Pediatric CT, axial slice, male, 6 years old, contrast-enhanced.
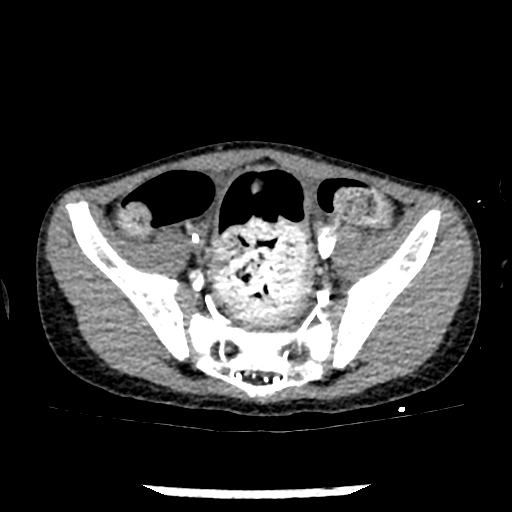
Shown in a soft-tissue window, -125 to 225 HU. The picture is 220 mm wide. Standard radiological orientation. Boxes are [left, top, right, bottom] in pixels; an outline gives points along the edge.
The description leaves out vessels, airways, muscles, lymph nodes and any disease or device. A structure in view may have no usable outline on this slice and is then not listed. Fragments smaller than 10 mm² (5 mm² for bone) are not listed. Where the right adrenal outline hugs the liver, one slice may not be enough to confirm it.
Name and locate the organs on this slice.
Large intestine: outline 257,166 283,168 301,180 308,197 308,229 291,221 275,224 251,221 216,238 215,204 203,215 142,237 124,233 117,224 116,212 122,197 160,172 179,168 201,170 213,178 220,193 233,175; outline 332,176 349,176 361,179 384,194 393,208 391,226 389,228 363,226 322,212 315,202 315,189 320,180
Rectum: outline 252,223 299,226 306,231 311,243 312,272 307,297 299,314 285,325 261,326 237,318 220,302 212,285 211,257 216,243 231,231
Bones: outline 79,202 87,205 102,236 128,265 176,283 174,299 186,330 195,315 231,328 270,334 299,332 327,322 334,344 350,289 383,265 428,212 436,210 439,222 425,262 386,308 346,364 335,366 330,354 320,362 318,377 265,395 251,395 202,370 198,366 201,355 189,336 186,337 188,354 183,358 176,357 165,346 133,302 80,247 67,209 69,204 with a hole 224,339 231,340 238,351 231,358 218,360 211,354 211,349 with a hole 294,339 301,340 308,347 308,357 301,364 278,356 278,350 with a hole 238,369 276,371 282,378 275,384 254,385 236,379 234,372
Skin surface: outline 237,140 307,148 350,164 434,186 461,203 473,223 479,242 481,302 471,342 457,366 444,379 404,399 345,413 249,417 117,395 81,379 62,363 44,332 36,293 38,236 44,217 57,196 83,182 148,166 202,146